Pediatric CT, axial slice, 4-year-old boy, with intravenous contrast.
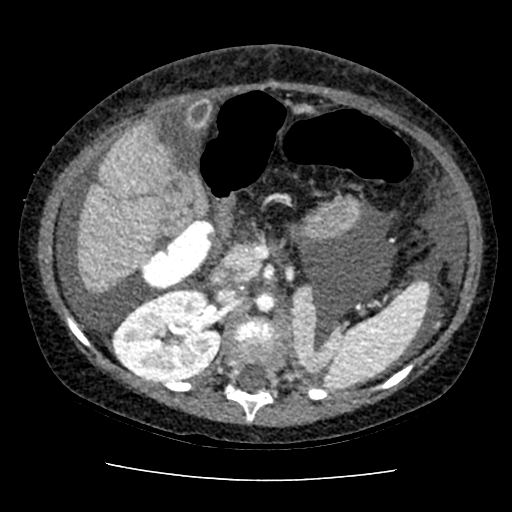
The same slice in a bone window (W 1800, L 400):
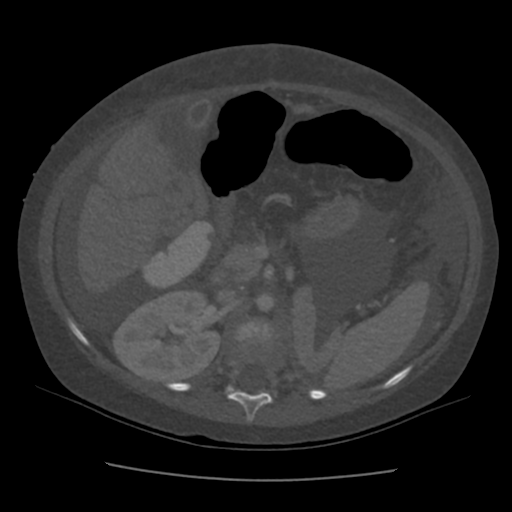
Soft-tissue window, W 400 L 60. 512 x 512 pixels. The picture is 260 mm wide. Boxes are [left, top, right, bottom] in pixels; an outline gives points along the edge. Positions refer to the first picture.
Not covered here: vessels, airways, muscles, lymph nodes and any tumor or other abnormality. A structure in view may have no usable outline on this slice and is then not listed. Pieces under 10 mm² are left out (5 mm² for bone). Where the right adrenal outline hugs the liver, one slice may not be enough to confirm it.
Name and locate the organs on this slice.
- Liver: outline 149,118 157,120 159,142 171,154 171,164 160,190 156,242 143,262 125,279 104,292 90,295 82,284 77,264 80,211 94,171 111,143 130,126; 28.8 cm²
- Right kidney: outline 180,290 199,291 206,295 199,320 206,328 219,333 217,353 202,371 185,379 161,381 141,377 120,362 112,344 112,334 138,307; 18.7 cm²
- Small intestine: outline 184,167 197,170 207,195 207,218 214,228 211,247 202,265 186,279 166,289 152,288 143,280 139,269 158,242 164,180 172,170; [290, 101, 315, 115]; 15.8 cm²
- Gallbladder: outline 201,98 208,99 210,101 211,110 205,123 200,128 191,130 187,120 188,109 193,102; 1.6 cm²
- Large intestine: outline 250,89 264,89 278,97 294,119 343,106 363,110 409,143 415,157 415,171 402,183 376,183 332,167 293,165 284,159 276,143 263,176 238,191 231,239 222,253 212,257 216,226 210,198 198,170 198,159 211,133 220,102 226,96; 39.8 cm²
- Duodenum: outline 216,266 221,266 225,268 228,271 230,277 228,282 224,286 218,288 212,287 208,280 208,275 210,271; 1.0 cm²
- Pancreas: outline 243,242 253,243 255,253 260,263 260,271 257,277 249,281 232,282 230,280 230,271 225,266 220,264 220,261 230,248 236,244; outline 303,283 308,283 311,286 316,317 313,351 315,353 319,351 338,324 342,323 345,325 335,353 327,366 316,374 309,374 302,368 294,349 291,303 296,288; 9.7 cm²
- Spinal canal: outline 253,366 258,367 263,375 263,383 258,389 255,390 243,387 240,382 241,373 246,368
- Stomach: outline 343,193 353,195 361,203 359,217 350,230 331,239 310,243 296,243 288,237 284,229 287,223 300,218 325,200; 6.4 cm²
- Spleen: outline 418,279 429,284 430,294 423,321 406,349 389,366 359,383 338,390 324,388 322,380 347,330 376,315; 14.5 cm²
- Bones: outline 68,319 70,319 82,333 87,340 89,344 88,345 81,341 72,331 68,323; [165, 381, 190, 391]; outline 229,385 235,390 242,391 250,395 257,394 261,391 267,392 271,396 272,401 270,403 265,403 260,406 255,411 253,418 249,420 247,419 247,413 244,407 235,400 229,399 227,397 226,388; outline 248,322 259,322 262,324 267,324 268,327 272,329 268,330 268,332 271,335 269,338 263,341 255,335 250,338 247,337 241,340 237,339 236,336 239,334 237,332 239,327; [308, 389, 326, 399]; outline 408,366 411,366 411,368 407,374 397,383 385,388 381,386 392,376
- Skin surface: outline 256,44 284,44 326,52 370,68 407,89 435,111 464,142 481,170 491,203 497,238 493,290 475,346 455,382 439,398 415,411 332,439 282,445 230,443 162,431 90,403 65,387 48,365 34,334 22,290 18,237 24,202 36,172 64,133 111,93 151,70 202,52